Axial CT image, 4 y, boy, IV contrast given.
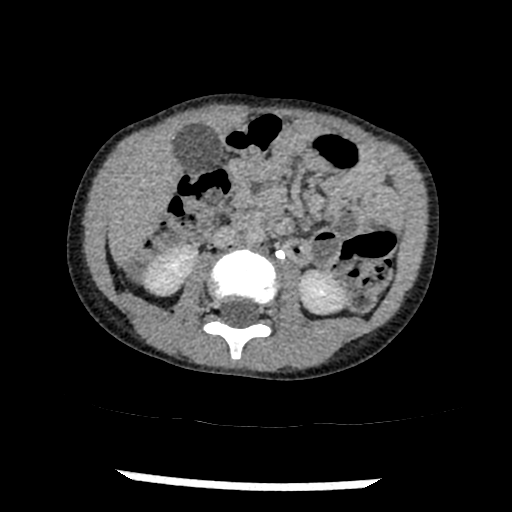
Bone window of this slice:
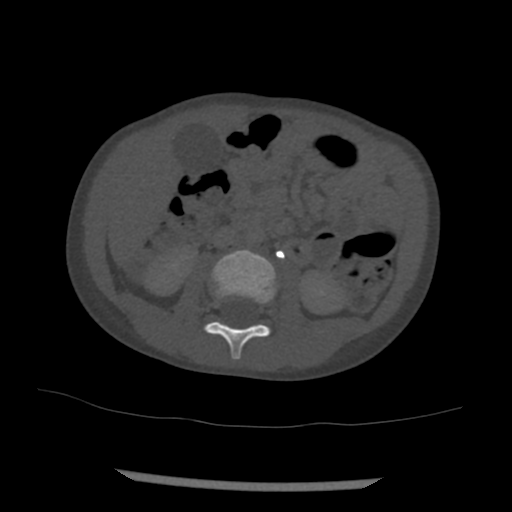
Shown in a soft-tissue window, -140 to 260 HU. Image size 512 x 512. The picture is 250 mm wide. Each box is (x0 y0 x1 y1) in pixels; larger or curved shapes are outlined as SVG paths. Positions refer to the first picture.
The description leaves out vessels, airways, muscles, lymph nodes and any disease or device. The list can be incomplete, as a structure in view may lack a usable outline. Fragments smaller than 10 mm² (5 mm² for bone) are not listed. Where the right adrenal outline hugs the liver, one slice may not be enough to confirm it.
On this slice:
- Liver: outline M165 135H168L171 154L181 176L161 217L145 238L142 247L127 261L118 262L112 256L108 238L109 213L115 190L135 158Z; (209 117 243 134)
- Large bowel: outline M219 167L227 170L232 181L233 190L229 199L232 211L228 220L200 245L178 241L161 250L143 268L142 284L133 283L123 267L143 248L148 236L164 215L182 177L185 174H202Z; (224 113 283 152); outline M388 255L393 256L394 259L393 274L388 287L369 312L364 314L351 312L348 309L346 291L332 273V264L337 261L346 262L355 256L373 260L381 259Z
- Right kidney: (143 242 198 296)
- Gallbladder: (172 122 222 172)
- Small bowel: outline M294 120H307L345 134L366 146L381 161L384 179L395 191L402 214L397 245L389 253L375 258L355 254L346 260L337 259L331 263L329 271L314 265L301 267L287 258L278 236L273 232L257 225L235 231L228 225L234 212L231 200L235 191L228 162L252 147L263 154L268 153L284 127Z
- Left kidney: (299 270 346 314)
- Bone: outline M211 321H218L232 328L239 329L261 323L266 325L270 329V332L268 335L264 337L250 338L242 346L240 357L238 359H234L231 356L230 346L226 340L219 334L208 333L203 328L207 323Z; outline M244 249L260 255L273 268L274 273L270 281L275 291L273 296L266 302L261 303L252 297L235 293L223 296H218L216 293L219 286L212 277L214 266L223 256L236 250Z
- Body surface (skin): outline M224 93L308 100L338 108L401 136L425 160L433 178L439 209L437 250L431 279L418 308L403 329L365 361L328 375L297 380L196 371L162 361L123 343L106 331L81 302L68 269L67 232L78 186L95 154L115 133L138 120L180 102Z